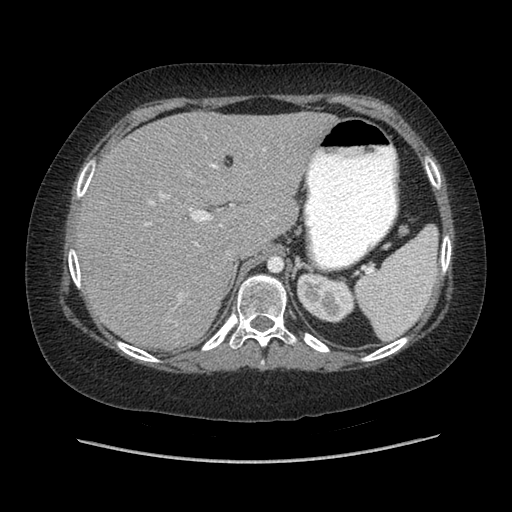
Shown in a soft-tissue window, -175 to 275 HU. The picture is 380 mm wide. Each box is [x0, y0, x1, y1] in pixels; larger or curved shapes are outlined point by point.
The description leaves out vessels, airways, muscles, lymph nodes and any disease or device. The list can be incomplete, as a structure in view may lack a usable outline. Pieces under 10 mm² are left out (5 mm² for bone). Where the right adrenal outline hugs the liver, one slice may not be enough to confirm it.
Transverse CT slice, 13 y, female, IV and oral contrast given.
Anatomy:
Liver at outline 192,112 230,115 319,112 333,114 336,118 316,139 306,157 294,194 298,213 293,224 233,262 217,311 198,338 178,348 149,349 124,339 97,315 80,270 77,249 80,215 99,165 124,137 153,122. Right adrenal gland at outline 238,261 240,264 237,267 234,281 227,295 223,299 233,279 235,266. The spinal canal is at [253, 316, 271, 331]. Left adrenal gland: outline 296,255 298,255 301,262 310,265 313,268 314,272 307,269 299,269 296,272 293,281 292,275 296,264. Left kidney: [297, 274, 353, 321]. The stomach is at outline 347,119 359,119 375,125 391,142 397,160 397,212 387,233 358,261 347,267 325,271 313,263 308,252 304,219 307,198 305,175 319,140 335,124. Spleen at outline 430,223 437,228 437,259 431,294 417,319 405,332 395,339 383,341 358,306 354,289 356,282. The pancreas is at [398, 223, 409, 237]. Bones at [68, 250, 80, 286]; outline 90,160 92,160 94,163 93,173 85,192 79,196 77,194 78,180 85,165; outline 119,342 143,350 155,358 157,361 147,361 134,357 122,350 118,345; outline 232,314 235,315 237,321 228,330 223,339 215,347 211,349 202,349 204,345 216,334; outline 261,275 273,278 281,284 285,292 285,305 282,314 283,327 295,340 288,343 273,335 265,345 261,345 254,337 247,337 236,348 231,347 230,340 240,325 238,311 240,289 249,278 with a hole 260,310 265,311 265,314 274,322 274,325 264,332 260,332 249,325 249,321; outline 307,333 325,345 328,350 325,352 321,352 309,345 304,339; outline 402,338 405,338 405,343 394,352 377,359 363,359 380,348; [425, 156, 439, 186]; [441, 237, 450, 271]. The skin surface is at outline 197,62 333,62 364,66 400,81 437,118 463,159 473,182 485,241 485,289 479,316 462,350 438,375 414,389 354,409 287,421 244,422 122,409 80,393 54,372 36,340 26,295 28,227 40,185 66,139 109,90 151,68.